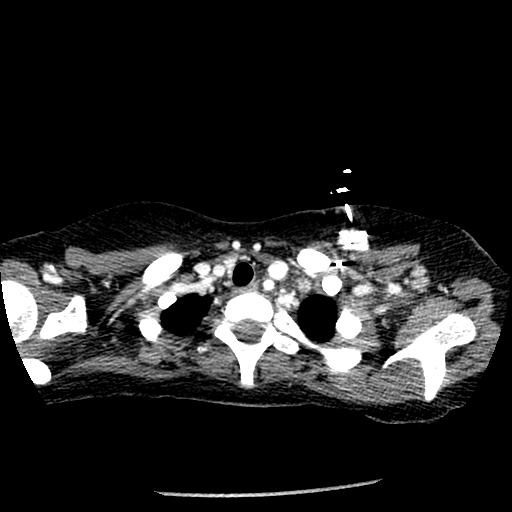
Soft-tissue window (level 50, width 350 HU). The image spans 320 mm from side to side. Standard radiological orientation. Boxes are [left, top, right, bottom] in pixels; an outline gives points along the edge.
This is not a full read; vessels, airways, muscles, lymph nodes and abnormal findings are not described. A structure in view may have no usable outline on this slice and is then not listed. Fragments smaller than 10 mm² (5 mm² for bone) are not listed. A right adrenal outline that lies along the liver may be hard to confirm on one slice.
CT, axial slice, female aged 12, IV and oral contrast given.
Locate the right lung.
At [162, 296, 208, 333].
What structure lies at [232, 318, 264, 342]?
Spinal canal.
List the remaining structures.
Esophagus: [237, 283, 257, 292]
Left lung: [300, 296, 335, 339]
Skeleton: [3, 280, 37, 342]; [23, 358, 50, 383]; outline 75,296 81,297 84,302 86,324 84,330 66,331 50,338 40,337 40,331 48,316 51,313 57,313 64,310 72,298; [139, 316, 161, 341]; outline 169,253 174,253 181,256 181,262 179,266 166,279 157,285 144,290 147,285 143,281 143,276 147,267 159,257; [158, 291, 176, 308]; outline 250,292 255,292 265,298 270,303 274,314 284,310 303,336 317,347 312,347 276,327 277,332 293,340 298,348 293,353 287,353 272,343 270,344 256,361 253,381 251,385 248,385 241,381 240,365 232,349 214,332 225,318 224,311 228,302 239,295 with a hole 244,318 268,323 259,343 247,345 239,342 230,331 229,328 233,322; [297, 248, 332, 276]; [320, 348, 360, 372]; [322, 275, 341, 295]; [336, 308, 361, 338]; outline 450,314 460,314 468,318 475,328 475,334 468,342 454,345 444,353 446,371 434,396 428,400 424,394 425,378 423,368 417,358 403,357 388,363 385,367 384,365 391,356 407,347 418,336
Outer skin contour: outline 145,200 168,202 236,222 264,220 340,204 370,204 453,224 471,236 510,276 510,297 485,368 458,407 435,421 423,424 383,423 353,411 312,405 242,407 190,399 130,396 51,401 40,392 28,373 1,302 1,241 54,230 112,206